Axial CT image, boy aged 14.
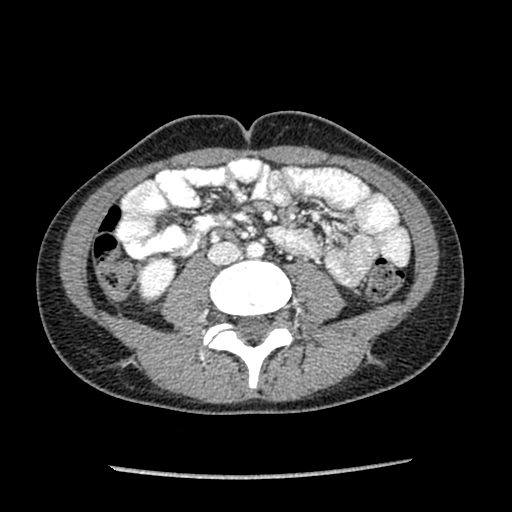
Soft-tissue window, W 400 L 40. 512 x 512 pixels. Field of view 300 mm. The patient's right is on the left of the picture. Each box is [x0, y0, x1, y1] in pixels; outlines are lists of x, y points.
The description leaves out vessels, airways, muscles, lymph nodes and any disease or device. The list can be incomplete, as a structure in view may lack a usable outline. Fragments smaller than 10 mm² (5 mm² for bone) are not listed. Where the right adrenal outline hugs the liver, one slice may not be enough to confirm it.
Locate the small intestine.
Outline 243,157 255,158 276,170 288,166 305,169 332,166 357,176 372,191 386,196 396,208 411,246 406,265 400,266 376,252 357,287 349,289 331,277 319,257 297,256 285,251 265,229 280,225 307,227 325,243 341,247 361,231 352,210 337,211 323,197 302,193 295,193 292,203 286,207 277,207 264,199 240,200 226,186 194,187 201,207 176,208 157,218 154,226 158,231 173,224 189,231 199,213 222,213 228,217 232,226 209,231 190,257 177,257 167,251 137,260 125,250 118,234 126,212 120,200 135,186 152,180 163,169 185,170 190,166 217,169.
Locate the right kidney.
Outline 164,258 169,259 174,263 174,276 167,287 156,298 146,300 142,297 140,291 140,275 142,271 152,262.
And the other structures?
Large intestine: outline 114,202 118,202 122,209 122,215 115,229 115,237 122,248 120,256 135,267 133,279 127,293 116,303 110,301 100,288 92,258 92,241 96,228 106,209; outline 378,255 385,257 399,269 404,271 406,277 403,284 385,299 378,302 371,302 365,299 365,287 373,261
Bones: outline 221,324 229,324 231,326 225,329 220,329 218,331 219,333 231,330 244,345 252,348 261,345 270,332 276,328 285,328 292,338 288,344 275,347 262,360 256,386 252,388 249,386 249,370 247,364 239,355 226,349 210,347 203,342 204,336 208,330; outline 254,260 271,263 283,272 289,281 291,290 287,301 273,311 253,315 233,314 219,309 210,295 210,291 214,290 215,281 223,272 233,266
Skin surface: outline 285,110 315,114 353,132 412,172 440,200 459,239 464,274 461,312 445,348 419,374 396,387 342,405 297,413 209,415 175,411 114,397 79,378 51,346 42,325 36,295 40,246 62,205 101,169 172,120 196,114 219,114 250,122 271,112